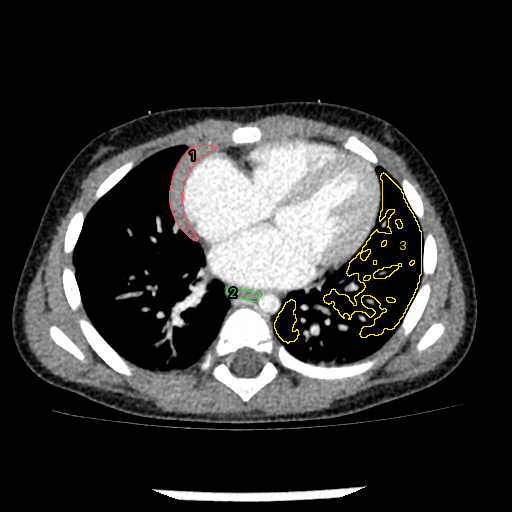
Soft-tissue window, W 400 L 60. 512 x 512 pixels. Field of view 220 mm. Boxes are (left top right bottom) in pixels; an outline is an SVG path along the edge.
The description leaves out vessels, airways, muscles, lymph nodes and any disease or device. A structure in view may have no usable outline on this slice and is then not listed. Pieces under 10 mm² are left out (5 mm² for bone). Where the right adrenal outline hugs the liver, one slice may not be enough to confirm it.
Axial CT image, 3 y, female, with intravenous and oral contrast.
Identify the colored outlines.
1: thymus
2: esophagus
3: left lung
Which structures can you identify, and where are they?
| Organ or tissue | Where |
|---|---|
| Right lung | outline M179 146L184 149L173 165L167 186L168 214L163 199L160 200L161 213L171 233L175 236L181 233L195 243L203 259L194 272L190 269L179 276L183 283L181 292L185 294L168 307L155 308L151 303H144L125 313L135 316L152 313L160 326L154 339L142 345H137L133 339L127 346L123 343L113 345L96 326L84 305L76 278L78 267L74 262V251L92 209L143 162Z with a hole M157 211L164 223L161 236L155 233L153 221Z with a hole M117 273H135L150 283L156 281L160 293L155 298L146 295L115 304L109 296L127 289L125 281Z; outline M218 285L221 286V293L227 301V308L221 318L215 335L204 349L199 352L190 351L184 340L181 341L184 348H178L175 333L178 332L182 334L189 328L194 327L195 324L190 318V312L201 306L206 295L211 294Z; about 28.3 cm² on this slice |
| Nipple region of the right breast | (87 140 114 166) |
| Thymus | outline M197 145H213L216 148L204 155L194 164L189 171L183 186V210L189 226L198 238L196 241L190 238L177 224L170 207L169 191L172 177L181 159L190 148Z; about 2.7 cm² on this slice |
| Heart | outline M282 138L328 143L367 161L375 170L379 183L375 220L352 255L332 271L305 285L279 291L233 285L210 271L203 244L185 212L184 187L195 165L208 154L231 146Z; about 43.7 cm² on this slice |
| Esophagus | (226 286 260 301) |
| Left lung | (274 299 299 343); outline M383 172L401 189L421 231V274L413 297L394 328H385L378 335L361 337V328L372 325L374 319L386 310L381 309L373 297L364 295L362 303L375 313L369 317L364 312L355 311L350 319L346 313L343 318L333 307L334 303L324 302L323 297L333 288L339 294L347 295L355 305L354 296L365 286L358 280L357 273L347 275L349 262L376 229L391 232L387 226L393 209H389L379 221L382 209L380 175Z with a hole M392 265L398 267L388 276H373L379 269Z; about 14.2 cm² on this slice |
| Nipple region of the left breast | (382 122 395 141) |
| Skeleton | (50 326 83 359); (62 269 80 309); (64 212 83 252); outline M81 320L87 322L123 361L130 372L128 375L116 371L95 351L86 339L82 331L80 325Z; outline M127 163H131V166L126 173L107 191L100 196H97L96 192L100 185L112 173Z; outline M268 362L272 364L276 369L274 377L246 401L230 387L220 381L214 374V370L219 365L223 364L228 369L229 372L236 378H256L261 373L264 366Z; (216 308 271 355); (232 127 261 143); outline M281 347L296 360L315 367L339 368L364 364L368 362H372V364L366 370L353 376L334 379L310 377L282 363L279 356V349Z; (345 136 376 162); (403 180 423 217); outline M426 284L429 286L430 289L428 300L419 319L412 329L406 334L403 327L404 319L418 292Z; (417 323 443 350); (423 235 437 273) |
| Outer skin contour | outline M292 101L337 104L384 120L415 146L436 175L461 232L476 296L473 336L456 367L429 387L352 415L253 424L168 421L129 415L62 389L36 374L23 358L16 342L14 299L44 210L59 179L77 154L102 133L163 110Z |